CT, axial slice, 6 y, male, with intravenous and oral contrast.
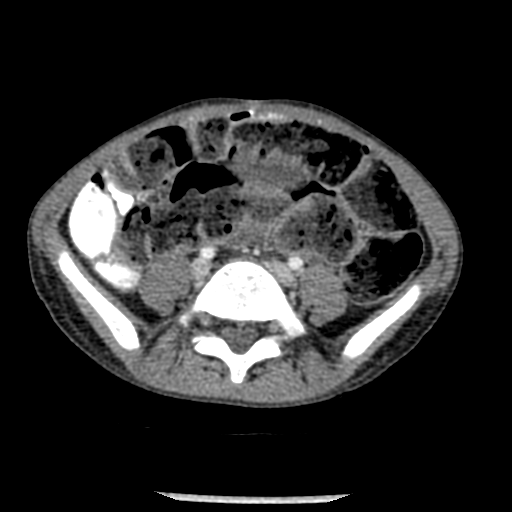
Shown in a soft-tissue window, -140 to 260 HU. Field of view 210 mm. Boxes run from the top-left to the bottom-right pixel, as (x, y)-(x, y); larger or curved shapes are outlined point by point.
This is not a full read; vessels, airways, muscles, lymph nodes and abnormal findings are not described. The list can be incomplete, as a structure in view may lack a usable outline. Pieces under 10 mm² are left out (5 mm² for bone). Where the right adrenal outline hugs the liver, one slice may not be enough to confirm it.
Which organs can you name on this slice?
Large intestine, small intestine and urinary bladder.
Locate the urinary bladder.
Outline (245, 158) (272, 159) (286, 162) (299, 168) (306, 176) (297, 183) (282, 188) (257, 185) (245, 179) (236, 169) (236, 163).
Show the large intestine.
Outline (210, 115) (221, 115) (233, 125) (304, 119) (340, 130) (376, 151) (402, 181) (419, 214) (427, 245) (413, 279) (380, 303) (359, 305) (347, 299) (337, 273) (330, 267) (286, 252) (262, 252) (207, 243) (191, 252) (152, 253) (143, 275) (131, 292) (123, 293) (103, 280) (76, 252) (68, 236) (66, 215) (72, 200) (90, 175) (138, 134) (159, 125).
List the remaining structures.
- Small intestine: (106, 182)-(134, 214); (225, 108)-(288, 122)
- Bones: outline (62, 252) (68, 254) (80, 273) (131, 322) (138, 339) (137, 347) (131, 349) (123, 347) (114, 337) (101, 316) (63, 273) (58, 262); outline (237, 261) (256, 264) (273, 278) (303, 331) (291, 335) (277, 319) (238, 320) (193, 309) (198, 295) (211, 278) (225, 265); outline (200, 336) (213, 336) (222, 339) (235, 354) (244, 354) (257, 341) (263, 338) (274, 338) (280, 353) (276, 356) (266, 357) (254, 362) (245, 371) (242, 380) (239, 383) (236, 383) (231, 379) (230, 368) (221, 358) (215, 355) (201, 353) (195, 349) (197, 342) (193, 341) (193, 339); outline (414, 285) (418, 286) (419, 293) (413, 304) (407, 310) (381, 332) (360, 354) (354, 357) (350, 357) (344, 354) (344, 350) (348, 342) (358, 331) (390, 308)
- Skin surface: outline (212, 97) (246, 100) (285, 98) (327, 108) (404, 156) (431, 183) (450, 209) (462, 242) (462, 264) (455, 289) (441, 315) (419, 342) (366, 385) (327, 401) (281, 409) (233, 408) (166, 397) (136, 387) (95, 363) (62, 332) (42, 303) (30, 274) (27, 229) (34, 207) (45, 191) (67, 170) (115, 135) (186, 102)